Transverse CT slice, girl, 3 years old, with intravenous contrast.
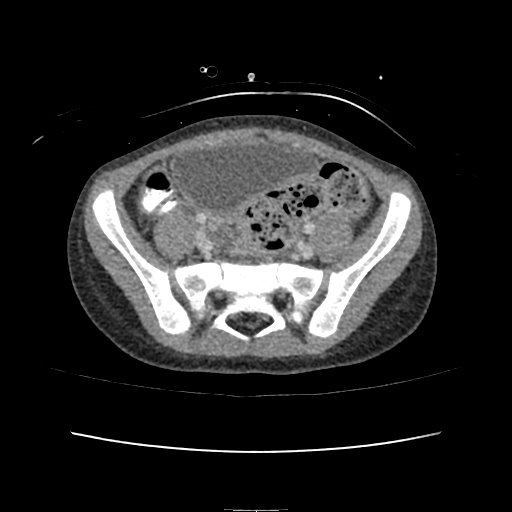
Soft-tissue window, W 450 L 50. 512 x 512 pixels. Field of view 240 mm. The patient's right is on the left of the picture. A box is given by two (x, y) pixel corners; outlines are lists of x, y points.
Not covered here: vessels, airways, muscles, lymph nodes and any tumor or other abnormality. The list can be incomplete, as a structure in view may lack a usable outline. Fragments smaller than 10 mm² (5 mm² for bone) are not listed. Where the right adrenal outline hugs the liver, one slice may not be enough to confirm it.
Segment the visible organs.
Large intestine at outline (158, 165) (164, 166) (169, 173) (179, 197) (179, 203) (175, 208) (162, 215) (150, 217) (146, 215) (140, 207) (139, 192) (142, 180) (147, 171); outline (332, 160) (350, 165) (365, 178) (370, 206) (363, 218) (352, 221) (332, 211) (314, 216) (301, 226) (293, 245) (280, 254) (265, 254) (242, 235) (237, 225) (238, 214) (250, 200) (285, 184) (313, 176) (323, 163). The urinary bladder is at outline (247, 139) (261, 139) (312, 154) (318, 160) (318, 167) (310, 175) (258, 193) (232, 213) (208, 213) (192, 205) (172, 177) (170, 163) (174, 155) (195, 146). Rectum at (227, 236)-(259, 257). Skeleton: outline (107, 190) (113, 194) (119, 221) (133, 248) (148, 263) (166, 272) (171, 294) (185, 311) (189, 320) (189, 326) (183, 332) (170, 333) (160, 326) (152, 303) (135, 270) (100, 227) (94, 214) (93, 203) (102, 192); outline (206, 262) (244, 266) (295, 264) (320, 270) (323, 275) (316, 292) (301, 307) (295, 305) (292, 293) (284, 287) (277, 287) (264, 294) (265, 300) (282, 317) (282, 329) (259, 336) (258, 333) (274, 321) (268, 313) (249, 310) (229, 313) (225, 323) (246, 338) (243, 339) (214, 325) (216, 318) (235, 301) (234, 292) (213, 287) (206, 293) (203, 306) (195, 309) (176, 280) (174, 272) (178, 268); outline (394, 192) (403, 194) (410, 203) (401, 235) (390, 250) (361, 279) (348, 300) (334, 332) (325, 337) (313, 334) (309, 325) (314, 312) (326, 297) (330, 275) (353, 265) (372, 246) (382, 228) (388, 212) (390, 197). The outer skin contour is at outline (234, 114) (275, 114) (313, 123) (400, 168) (415, 182) (426, 202) (435, 231) (436, 278) (423, 319) (398, 345) (368, 361) (304, 373) (186, 372) (156, 367) (132, 357) (106, 337) (89, 318) (74, 290) (67, 256) (71, 217) (87, 181) (106, 163) (178, 128) (207, 118).